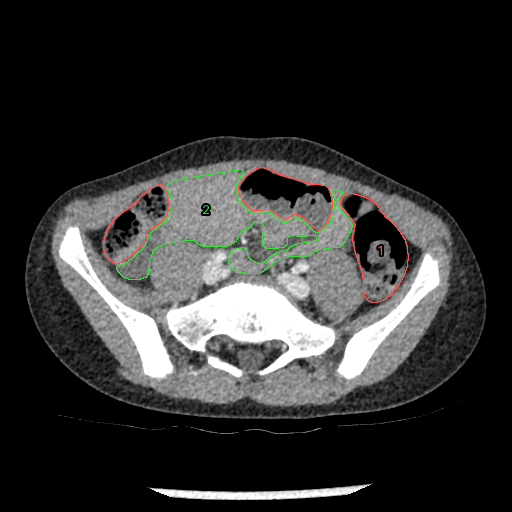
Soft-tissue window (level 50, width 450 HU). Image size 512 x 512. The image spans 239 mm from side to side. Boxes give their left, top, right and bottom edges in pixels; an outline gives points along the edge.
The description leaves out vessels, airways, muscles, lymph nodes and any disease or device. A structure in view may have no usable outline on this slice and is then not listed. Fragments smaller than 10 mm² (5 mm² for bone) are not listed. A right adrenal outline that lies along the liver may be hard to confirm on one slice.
Axial CT, boy aged 7, with intravenous contrast.
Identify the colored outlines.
1: large intestine
2: small intestine
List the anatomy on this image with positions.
- Large intestine: outline (157, 184) (161, 184) (167, 193) (169, 205) (166, 216) (147, 232) (143, 243) (134, 253) (119, 263) (112, 262) (107, 258) (103, 250) (103, 240) (108, 226) (117, 215); outline (258, 167) (264, 167) (311, 184) (327, 186) (332, 199) (332, 208) (325, 225) (317, 230) (297, 214) (282, 219) (268, 209) (255, 211) (250, 209) (241, 199) (238, 185) (249, 172); outline (347, 193) (358, 194) (375, 202) (400, 231) (407, 245) (408, 260) (405, 273) (392, 293) (381, 301) (371, 302) (364, 296) (362, 273) (352, 242) (355, 225) (340, 205) (342, 196); about 23.9 cm² on this slice
- Small intestine: outline (238, 169) (243, 172) (235, 189) (238, 199) (248, 210) (253, 213) (270, 212) (283, 222) (296, 216) (316, 232) (324, 228) (332, 217) (332, 189) (341, 190) (343, 193) (337, 204) (352, 224) (343, 244) (319, 249) (303, 257) (284, 257) (259, 273) (235, 271) (228, 263) (233, 249) (244, 247) (252, 260) (261, 263) (294, 244) (316, 239) (314, 235) (291, 235) (284, 247) (266, 248) (262, 245) (263, 226) (254, 221) (236, 241) (226, 246) (202, 246) (193, 240) (183, 240) (157, 247) (151, 255) (146, 277) (128, 279) (117, 271) (116, 267) (139, 251) (150, 232) (168, 216) (171, 207) (167, 189) (169, 182); about 22.1 cm² on this slice
- Skeleton: outline (70, 227) (76, 227) (79, 230) (88, 261) (105, 288) (124, 305) (149, 316) (155, 322) (172, 365) (171, 372) (164, 377) (152, 377) (144, 373) (136, 346) (118, 316) (99, 293) (60, 257) (60, 245); outline (240, 282) (273, 288) (304, 317) (330, 328) (334, 332) (333, 343) (317, 355) (296, 357) (273, 371) (260, 374) (289, 349) (281, 339) (241, 341) (220, 333) (207, 339) (201, 351) (190, 349) (172, 333) (166, 318) (170, 310) (187, 306); left=208, top=356, right=241, bottom=376; outline (426, 254) (437, 261) (439, 283) (381, 341) (359, 374) (349, 379) (340, 374) (337, 370) (344, 357) (348, 342) (354, 334) (385, 317) (400, 303) (410, 290)
- Outer skin contour: outline (220, 136) (310, 140) (364, 164) (441, 206) (467, 240) (479, 267) (485, 292) (483, 327) (463, 365) (431, 392) (391, 409) (358, 415) (270, 420) (202, 418) (145, 409) (102, 393) (70, 371) (38, 331) (26, 296) (26, 259) (41, 219) (59, 197) (80, 184) (118, 172) (178, 146)